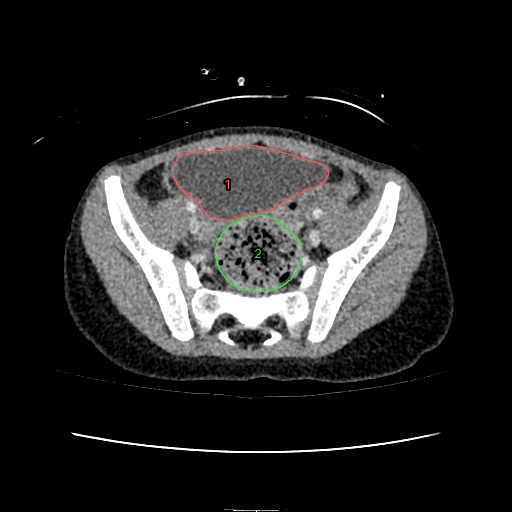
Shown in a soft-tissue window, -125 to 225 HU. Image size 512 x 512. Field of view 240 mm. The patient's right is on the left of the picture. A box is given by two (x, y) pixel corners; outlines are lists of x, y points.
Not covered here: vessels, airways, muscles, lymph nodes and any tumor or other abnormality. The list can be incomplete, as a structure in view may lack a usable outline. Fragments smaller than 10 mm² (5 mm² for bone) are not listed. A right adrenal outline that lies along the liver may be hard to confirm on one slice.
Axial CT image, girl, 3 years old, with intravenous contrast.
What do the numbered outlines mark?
1: urinary bladder
2: rectum
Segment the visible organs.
[{"structure": "urinary bladder", "location": ["outline (246, 145) (271, 148) (321, 163) (327, 167) (328, 175) (319, 185) (270, 210) (230, 220) (211, 218) (178, 186) (173, 177) (173, 165) (185, 153)"]},
{"structure": "rectum", "location": ["outline (255, 215) (266, 215) (277, 220) (297, 237) (301, 245) (300, 262) (295, 274) (282, 286) (269, 291) (249, 291) (234, 286) (220, 271) (215, 257) (216, 243) (222, 232) (232, 223)"]},
{"structure": "large intestine", "location": ["outline (343, 178) (350, 178) (357, 184) (358, 189) (355, 194) (347, 199) (319, 203) (312, 207) (299, 232) (292, 230) (274, 215) (274, 212) (278, 208) (295, 196) (311, 191) (325, 184) (337, 182)"]},
{"structure": "skeleton", "location": ["outline (111, 176) (119, 177) (125, 201) (146, 239) (172, 255) (172, 263) (187, 305) (187, 316) (193, 333) (186, 340) (173, 335) (144, 271) (114, 229) (104, 185) (104, 181)", "outline (187, 262) (194, 268) (204, 288) (246, 298) (269, 297) (293, 292) (300, 286) (306, 271) (313, 266) (315, 273) (308, 291) (307, 315) (293, 325) (289, 325) (279, 312) (275, 312) (252, 327) (246, 326) (234, 315) (224, 311) (214, 318) (209, 327) (203, 326) (192, 309) (194, 292) (186, 279) (184, 267)", "(219, 332)-(232, 344)", "(265, 332)-(280, 345)", "outline (389, 182) (399, 187) (391, 232) (384, 244) (356, 276) (325, 336) (319, 341) (311, 341) (308, 337) (313, 311) (328, 267) (328, 258) (352, 244) (361, 235) (376, 212) (385, 186)"]},
{"structure": "outer skin contour", "location": ["outline (225, 126) (276, 126) (305, 132) (392, 166) (414, 184) (435, 224) (453, 292) (451, 323) (435, 348) (399, 373) (363, 382) (332, 384) (272, 379) (171, 382) (127, 372) (107, 360) (85, 339) (66, 305) (63, 258) (72, 217) (87, 185) (103, 166) (117, 158) (187, 134)"]}]